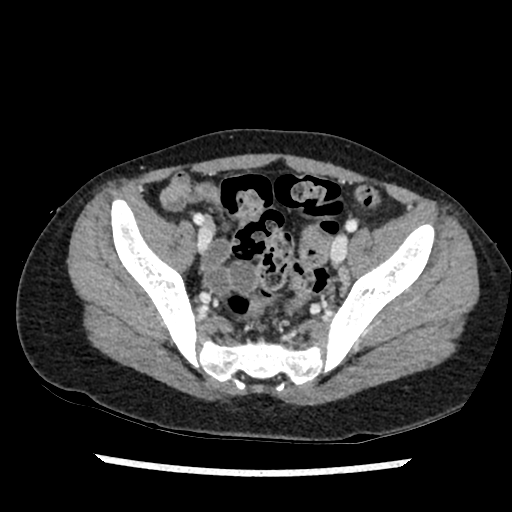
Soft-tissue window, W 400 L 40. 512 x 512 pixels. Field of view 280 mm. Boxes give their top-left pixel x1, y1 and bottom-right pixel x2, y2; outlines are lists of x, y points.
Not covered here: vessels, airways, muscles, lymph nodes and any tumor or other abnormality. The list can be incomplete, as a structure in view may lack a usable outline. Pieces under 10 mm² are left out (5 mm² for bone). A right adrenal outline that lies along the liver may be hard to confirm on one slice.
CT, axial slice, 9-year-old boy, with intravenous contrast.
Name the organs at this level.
Small intestine and large intestine.
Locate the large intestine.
Outline [256, 172, 273, 176, 285, 172, 308, 173, 336, 180, 343, 186, 346, 206, 340, 231, 333, 237, 329, 249, 327, 264, 331, 280, 326, 290, 312, 297, 295, 314, 289, 315, 284, 310, 290, 296, 286, 287, 280, 298, 265, 307, 261, 319, 239, 321, 226, 312, 224, 298, 232, 293, 252, 294, 259, 286, 259, 277, 253, 262, 236, 258, 230, 249, 236, 222, 220, 206, 219, 183, 226, 175]; x1=354 y1=183 x2=382 y2=212.
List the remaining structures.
Small intestine: outline [178, 171, 215, 181, 217, 205, 232, 223, 228, 240, 229, 252, 235, 260, 251, 264, 257, 274, 257, 285, 250, 292, 229, 291, 217, 297, 204, 285, 200, 275, 201, 257, 219, 235, 219, 227, 214, 213, 204, 204, 188, 205, 178, 211, 169, 211, 163, 207, 159, 198, 160, 191]
Skeleton: outline [116, 200, 123, 200, 127, 204, 146, 245, 182, 279, 194, 317, 197, 366, 180, 351, 151, 298, 119, 258, 111, 224, 112, 204]; outline [207, 341, 227, 348, 263, 343, 280, 346, 294, 352, 316, 347, 319, 349, 322, 364, 316, 375, 300, 384, 294, 382, 285, 371, 259, 377, 240, 368, 221, 381, 208, 373, 200, 362, 200, 353]; x1=235 y1=380 x2=244 y2=389; x1=277 y1=384 x2=283 y2=390; outline [425, 224, 433, 229, 433, 241, 420, 274, 372, 318, 343, 358, 325, 371, 330, 325, 355, 282, 386, 261, 415, 229]
Outer skin contour: outline [243, 128, 320, 132, 352, 140, 378, 152, 454, 198, 510, 263, 510, 298, 493, 349, 470, 394, 455, 411, 400, 433, 361, 436, 334, 443, 222, 439, 167, 431, 137, 421, 51, 385, 32, 367, 18, 335, 18, 286, 32, 247, 57, 209, 86, 182, 118, 164, 204, 134]